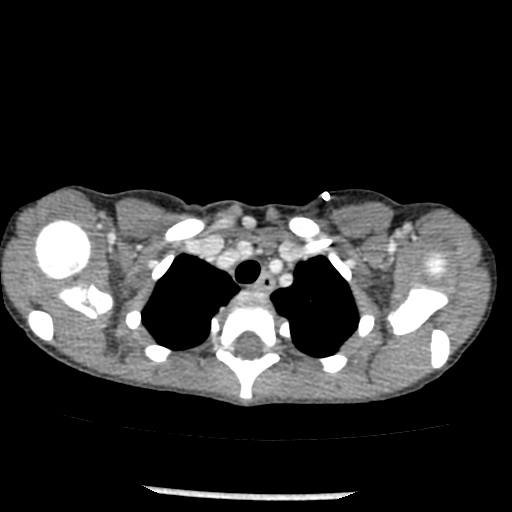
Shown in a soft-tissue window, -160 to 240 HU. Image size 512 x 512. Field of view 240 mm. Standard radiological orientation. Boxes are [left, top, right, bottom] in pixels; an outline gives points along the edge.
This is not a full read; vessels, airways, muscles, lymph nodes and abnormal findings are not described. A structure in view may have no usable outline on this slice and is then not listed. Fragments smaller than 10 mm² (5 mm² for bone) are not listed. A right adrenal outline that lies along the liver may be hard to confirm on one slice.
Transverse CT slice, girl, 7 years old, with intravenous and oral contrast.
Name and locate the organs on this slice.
The right lung is at outline 181,254 195,256 227,273 239,288 211,317 209,332 200,343 185,349 172,349 160,344 151,334 142,321 142,312 157,282. Spinal canal at [233, 331, 263, 360]. Esophagus: [256, 271, 275, 288]. Left lung at outline 316,256 326,258 347,283 358,315 353,332 334,353 323,357 310,355 295,345 289,321 277,311 271,299 276,290 292,284 294,270 299,262. Skeleton at [29, 311, 53, 340]; [36, 221, 89, 278]; [60, 285, 112, 318]; [126, 311, 140, 328]; [146, 345, 169, 362]; [152, 255, 173, 279]; [166, 219, 203, 240]; [210, 318, 219, 331]; outline 257,307 266,310 272,317 275,335 274,343 268,346 253,330 244,330 223,350 242,360 259,359 268,353 276,354 279,359 256,376 251,385 251,396 244,398 240,396 241,384 235,372 219,359 216,353 220,348 224,347 221,342 221,336 228,316 236,308; [280, 322, 289, 336]; [290, 217, 318, 236]; [321, 354, 346, 372]; [329, 253, 351, 280]; [359, 315, 373, 336]; outline 422,287 443,294 447,299 446,303 435,310 414,330 399,335 394,333 394,329 388,317 408,298 411,290; [430, 329, 449, 367]. Outer skin contour at outline 70,186 104,192 155,190 191,202 237,201 250,204 300,203 333,190 363,189 403,202 440,204 473,225 491,249 496,267 496,290 491,311 471,344 445,372 415,391 380,401 243,406 95,377 62,363 37,346 1,301 1,228 25,204.